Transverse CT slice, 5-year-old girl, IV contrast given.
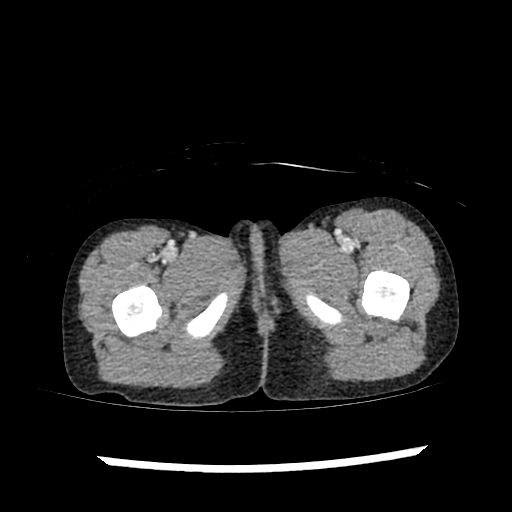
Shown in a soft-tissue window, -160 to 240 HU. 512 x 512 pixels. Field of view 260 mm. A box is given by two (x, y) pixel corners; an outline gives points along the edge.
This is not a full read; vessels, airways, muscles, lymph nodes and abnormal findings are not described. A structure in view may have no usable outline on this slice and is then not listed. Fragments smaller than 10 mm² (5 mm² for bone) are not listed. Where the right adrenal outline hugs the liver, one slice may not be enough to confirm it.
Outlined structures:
Left proximal femur: (362, 270)-(410, 320); about 5.1 cm² on this slice
Other bones: (112, 285)-(162, 336); outline (223, 293) (227, 297) (225, 307) (211, 330) (205, 335) (196, 337) (189, 333) (187, 325) (194, 318) (203, 312) (214, 299); outline (309, 295) (314, 296) (336, 310) (340, 314) (340, 320) (335, 323) (329, 323) (319, 318) (312, 311) (307, 303) (307, 296)
Outer skin contour: outline (375, 197) (394, 198) (417, 209) (440, 236) (453, 267) (459, 313) (457, 334) (445, 359) (423, 381) (391, 393) (336, 401) (279, 401) (270, 398) (260, 387) (246, 397) (204, 407) (136, 403) (111, 395) (86, 393) (71, 381) (62, 346) (64, 289) (78, 250) (97, 229) (117, 220) (154, 218) (187, 222) (226, 237) (239, 222) (262, 220) (275, 225) (282, 235) (320, 208)